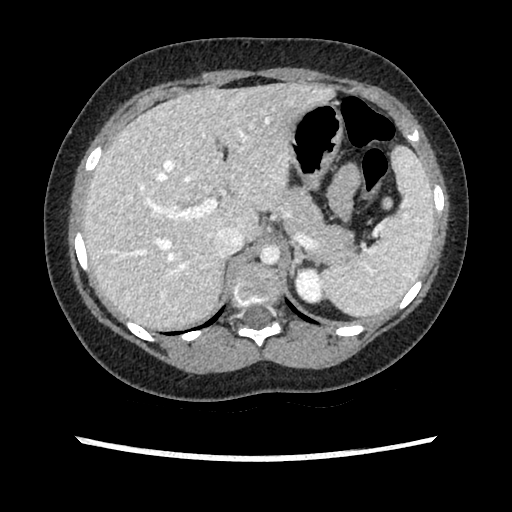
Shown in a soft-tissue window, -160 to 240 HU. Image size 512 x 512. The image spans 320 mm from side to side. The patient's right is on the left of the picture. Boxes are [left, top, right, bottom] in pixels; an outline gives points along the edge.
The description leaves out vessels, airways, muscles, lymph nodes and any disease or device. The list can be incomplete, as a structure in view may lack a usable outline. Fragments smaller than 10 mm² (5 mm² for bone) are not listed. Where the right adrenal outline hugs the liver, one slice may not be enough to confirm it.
CT, axial slice, 10 y, female, with intravenous contrast.
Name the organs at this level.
Spinal canal, liver, spleen, stomach, pancreas, small intestine, large intestine, left adrenal gland and left kidney.
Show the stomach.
Outline 323,102 332,104 337,110 343,135 323,178 316,189 310,191 302,184 299,174 289,162 291,130 303,112; 13.2 cm².
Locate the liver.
Outline 304,81 327,84 335,94 309,106 294,120 289,133 288,178 283,196 274,208 259,213 261,232 258,238 227,259 221,293 213,309 199,321 169,328 142,325 120,315 94,280 84,233 84,209 90,181 100,157 113,138 148,109 189,91; 149.0 cm².
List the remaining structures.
Spinal canal: [241, 304, 271, 328]
Spleen: outline 398,144 416,156 431,185 435,212 431,245 420,272 397,300 377,313 351,316 326,297 319,273 333,264 347,264 372,246 396,215 402,195 395,182 390,152; 35.2 cm²
Pancreas: outline 296,185 308,192 320,210 324,224 338,224 354,233 354,245 358,252 343,265 325,264 306,252 306,249 319,242 300,231 288,234 282,219 273,212 281,203 287,189; 12.5 cm²
Small intestine: [326, 161, 361, 223]; 5.8 cm²
Large intestine: outline 344,95 354,95 365,100 388,116 396,125 395,139 389,143 377,145 388,157 389,173 373,203 365,203 360,199 363,182 360,172 360,151 353,147 346,138 339,109 340,100; 13.9 cm²
Left adrenal gland: outline 300,255 313,257 320,263 317,266 309,260 304,259 302,263 296,265 293,277 291,279 288,271 289,267 294,258; 1.1 cm²
Left kidney: [295, 267, 323, 303]; 3.3 cm²
Bones: [74, 234, 87, 268]; [86, 147, 101, 170]; [128, 322, 152, 340]; [182, 331, 200, 340]; [236, 296, 261, 305]; outline 275,323 279,326 279,331 277,333 265,337 260,345 258,345 251,337 239,334 239,331 242,328 260,330 265,327 271,327; [336, 325, 362, 336]; [400, 282, 420, 307]; [408, 130, 418, 141]; [434, 186, 444, 210]
Skin surface: outline 228,37 317,38 370,50 395,65 414,84 442,119 459,150 467,184 469,218 465,252 455,284 435,320 410,349 378,373 346,387 316,393 263,393 221,401 179,401 151,395 114,376 89,353 54,293 44,249 46,190 60,146 83,107 109,76 144,52 189,40